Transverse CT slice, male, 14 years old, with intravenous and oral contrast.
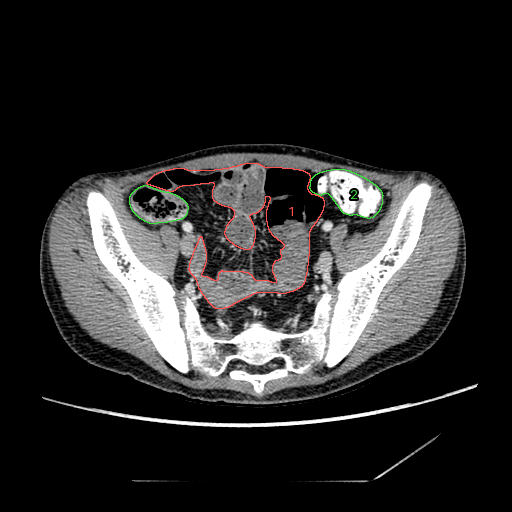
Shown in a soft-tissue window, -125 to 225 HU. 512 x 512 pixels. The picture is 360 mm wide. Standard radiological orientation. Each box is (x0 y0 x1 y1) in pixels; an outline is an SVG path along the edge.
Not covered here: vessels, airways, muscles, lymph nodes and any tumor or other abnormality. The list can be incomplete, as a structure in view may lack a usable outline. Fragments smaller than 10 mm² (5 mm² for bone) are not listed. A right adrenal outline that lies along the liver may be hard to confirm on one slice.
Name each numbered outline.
1: small intestine
2: large intestine
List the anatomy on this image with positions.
Small intestine: outline M244 163L293 168L309 173L307 188L323 198L324 206L309 232L308 265L302 286L286 293L257 292L228 307L215 308L201 293L188 269L198 239L202 237L206 251L203 276L216 280L221 270L243 271L256 280L275 282L272 265L281 257L280 249L284 245L267 226L266 209L270 198L266 196L263 207L249 216L255 238L251 248L243 249L230 242L224 234L234 211L213 200L212 182L183 185L173 191L146 182L154 174L173 168L213 170Z. The large intestine is at (129 185 188 223); (309 169 383 218). Skeleton at outline M92 192L101 194L109 202L138 260L163 277L174 291L172 297L187 354L186 371L174 367L157 350L139 323L138 316H135L136 311L127 290L99 258L93 243L87 205Z; outline M420 184L429 186L430 196L415 247L386 282L374 307L376 311L371 314L352 348L338 362L329 366L325 361L330 344L329 325L323 333L325 346L320 359L301 373L289 369L285 376L268 380L259 392L251 382L233 379L230 373L242 371L262 375L285 369L287 362L281 355L260 363L233 357L215 376L206 371L204 365L192 362L185 324L187 297L197 312L201 328L214 340L233 338L254 324L272 332L282 330L284 334H301L310 328L312 322L320 323L325 313L330 324L342 278L371 261L381 251L405 199Z. The outer skin contour is at outline M230 144L301 146L388 170L426 172L445 186L463 225L465 272L455 311L442 334L426 352L408 363L313 401L274 407H242L206 403L157 391L129 377L97 367L72 350L54 322L40 279L42 234L61 195L74 182L91 174L149 166L197 150Z.